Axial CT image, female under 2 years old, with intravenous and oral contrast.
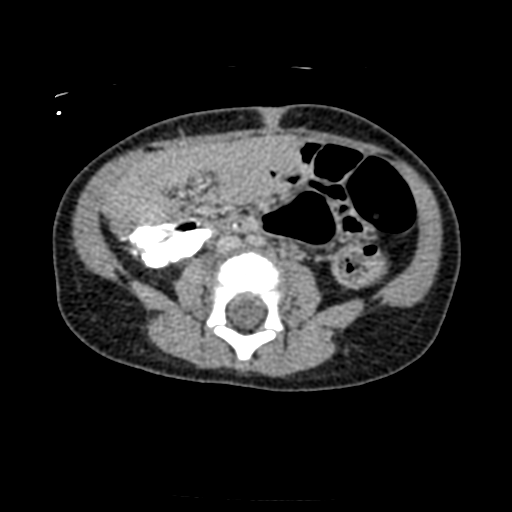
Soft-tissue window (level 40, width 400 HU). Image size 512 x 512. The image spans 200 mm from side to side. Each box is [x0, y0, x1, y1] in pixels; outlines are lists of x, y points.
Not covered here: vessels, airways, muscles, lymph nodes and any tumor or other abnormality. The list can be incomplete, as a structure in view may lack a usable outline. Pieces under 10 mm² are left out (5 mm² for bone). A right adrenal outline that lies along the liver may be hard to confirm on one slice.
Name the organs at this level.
Small intestine and large intestine.
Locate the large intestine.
At [119, 223, 155, 257]; outline 302,190 314,190 325,195 337,215 338,232 324,246 302,245 260,230 259,216 263,212; [331, 241, 388, 289]; outline 371,154 391,162 411,188 417,205 417,217 413,227 404,234 387,235 374,230 358,216 348,200 345,191 346,180 362,160; 15.9 cm².
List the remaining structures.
Small intestine: outline 268,134 304,135 362,149 364,155 343,181 343,194 351,211 377,237 341,244 338,210 326,193 314,188 297,189 262,210 256,217 256,231 219,233 208,238 195,254 161,268 147,266 140,255 156,228 155,221 137,223 118,234 110,229 102,213 102,199 111,182 137,160 193,144; 31.7 cm²
Bones: outline 249,252 265,258 278,273 278,281 273,289 279,295 276,307 282,328 275,332 272,339 258,346 247,359 240,359 233,346 217,335 207,321 214,308 215,289 220,285 218,274 221,266 234,256 with a hole 243,291 258,293 268,306 269,312 264,331 243,336 224,325 225,304 236,293
Skin surface: outline 295,103 332,106 373,122 411,150 445,190 459,227 460,264 447,313 428,348 406,367 367,383 318,391 271,391 158,375 113,361 82,342 67,325 58,306 52,260 54,219 60,200 76,175 113,144 167,118 216,108